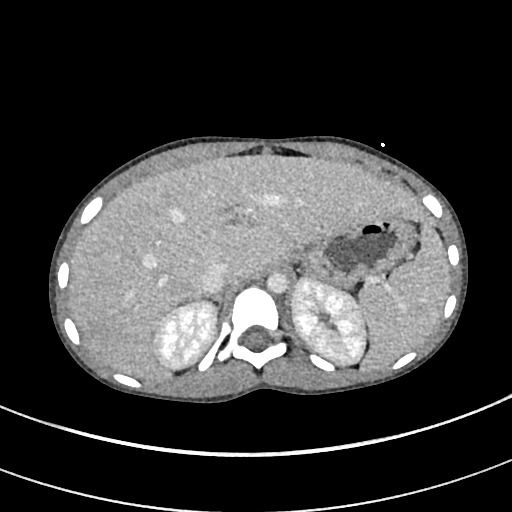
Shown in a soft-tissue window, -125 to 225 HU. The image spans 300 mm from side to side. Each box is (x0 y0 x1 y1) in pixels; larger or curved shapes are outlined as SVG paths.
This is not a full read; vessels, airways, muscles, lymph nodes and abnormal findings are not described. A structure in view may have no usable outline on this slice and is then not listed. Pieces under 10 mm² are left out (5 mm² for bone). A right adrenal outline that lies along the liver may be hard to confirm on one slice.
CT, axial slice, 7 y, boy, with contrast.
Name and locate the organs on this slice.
- Liver: outline M244 156L311 158L356 168L406 192L437 225L395 216L369 219L324 239L304 243L283 258L229 281H225L226 264L223 261L212 263L201 273V294L169 310L155 326L151 342L153 356L171 376L146 379L112 367L88 347L70 312L68 281L72 256L79 240L102 210L132 185L178 168Z
- Right kidney: outline M205 300L211 302L217 311L216 329L209 347L195 363L181 369L167 368L158 360L154 352V336L158 324L166 315L177 308Z
- Right adrenal: (211 294 222 308)
- Vertebral canal: (243 326 269 351)
- Left kidney: outline M302 277L337 288L356 302L365 325V345L357 362L341 364L327 359L313 350L297 333L292 319L291 300L296 283Z
- Left adrenal: (302 271 321 279)
- Stomach: outline M377 219L403 220L415 229L413 245L391 267L356 279H339L323 273L308 262L309 254L330 238Z
- Spleen: outline M423 224L437 232L449 271L447 296L439 318L424 340L407 353L381 367H360L370 349V339L359 293L370 285H379L388 292L391 290V273L412 261L422 248L420 231Z
- Bone: (58 263 68 287); (64 319 79 343); outline M96 198L101 199V206L99 210L89 221L83 223L81 221V216L84 209L92 200Z; (114 374 139 387); outline M225 322L229 326L230 330L219 343L212 362L207 368L201 370L199 368V364L220 336L222 331V325Z; outline M253 287L264 291L272 299L277 312V326L271 330L259 324H252L238 336L237 344L254 353L262 352L270 346H275L279 343L285 345V351L281 355L269 359L260 367H256L247 360L235 357L231 351L221 360L218 357L230 342L231 332L234 328L232 314L235 299L243 291Z; (310 355 333 370); (393 352 415 368); (423 195 441 217); (444 295 456 317); (448 245 458 265)
- Body surface (skin): outline M199 136L346 138L378 148L426 179L455 212L467 252L468 276L463 306L444 343L418 367L395 379L360 389L316 395L261 389L217 403L164 401L122 393L88 373L64 346L50 310V264L60 233L81 200L115 169L168 142Z